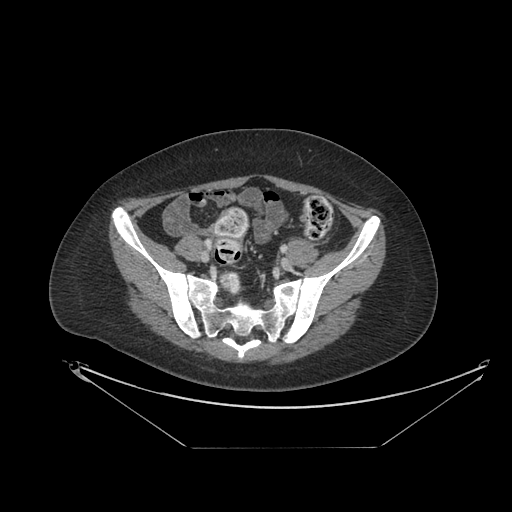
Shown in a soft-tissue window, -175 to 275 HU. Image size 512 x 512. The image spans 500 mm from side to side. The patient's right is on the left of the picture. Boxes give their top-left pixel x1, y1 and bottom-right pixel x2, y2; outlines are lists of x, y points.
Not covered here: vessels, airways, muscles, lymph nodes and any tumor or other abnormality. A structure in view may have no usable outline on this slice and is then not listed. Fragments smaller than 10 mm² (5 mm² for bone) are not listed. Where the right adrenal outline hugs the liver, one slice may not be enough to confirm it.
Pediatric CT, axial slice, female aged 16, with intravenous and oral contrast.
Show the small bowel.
Outline [251, 186, 268, 188, 277, 192, 289, 214, 288, 219, 271, 234, 268, 242, 261, 245, 254, 243, 252, 220, 256, 211, 253, 208, 240, 205, 237, 200, 218, 207, 207, 197, 204, 206, 198, 207, 193, 204, 189, 206, 189, 218, 195, 225, 202, 228, 213, 224, 211, 236, 198, 234, 171, 236, 165, 232, 162, 221, 163, 209, 181, 194, 224, 189, 239, 194].
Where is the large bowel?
Outline [234, 206, 245, 211, 248, 218, 248, 227, 242, 240, 243, 247, 241, 257, 229, 266, 222, 266, 214, 260, 212, 253, 214, 226, 220, 213, 224, 209]; outline [227, 271, 235, 272, 239, 277, 240, 288, 236, 294, 230, 293, 225, 290, 220, 283, 220, 275, 223, 272]; outline [311, 195, 324, 196, 330, 203, 334, 212, 334, 220, 331, 228, 321, 239, 318, 240, 308, 239, 304, 235, 303, 223, 300, 219, 303, 213, 304, 200].
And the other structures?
Bone: outline [118, 207, 127, 214, 140, 243, 158, 265, 216, 285, 213, 302, 217, 308, 234, 308, 241, 304, 265, 312, 276, 303, 276, 286, 330, 272, 352, 250, 364, 224, 372, 216, 376, 216, 379, 223, 363, 251, 326, 282, 305, 332, 295, 341, 285, 341, 294, 322, 294, 312, 283, 320, 283, 328, 272, 342, 268, 334, 255, 325, 245, 335, 238, 334, 233, 326, 225, 325, 214, 336, 209, 336, 200, 321, 199, 310, 190, 298, 188, 301, 199, 334, 192, 337, 186, 333, 173, 315, 168, 288, 155, 266, 119, 233, 112, 217]; outline [224, 338, 231, 339, 239, 346, 242, 346, 252, 340, 259, 340, 260, 343, 255, 347, 251, 347, 245, 350, 243, 355, 240, 357, 238, 355, 238, 351, 235, 348, 228, 345, 222, 340]
Body surface (skin): outline [243, 128, 298, 130, 330, 140, 375, 166, 408, 198, 431, 249, 437, 275, 437, 302, 426, 331, 403, 353, 372, 369, 324, 385, 291, 391, 232, 391, 180, 379, 101, 341, 70, 333, 58, 324, 48, 297, 52, 264, 64, 234, 96, 189, 119, 171, 163, 148, 195, 136]